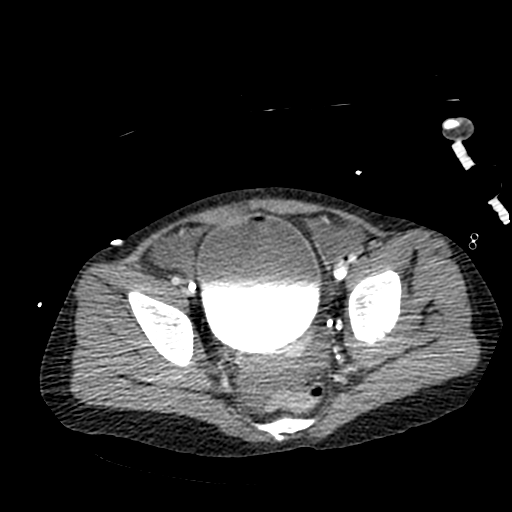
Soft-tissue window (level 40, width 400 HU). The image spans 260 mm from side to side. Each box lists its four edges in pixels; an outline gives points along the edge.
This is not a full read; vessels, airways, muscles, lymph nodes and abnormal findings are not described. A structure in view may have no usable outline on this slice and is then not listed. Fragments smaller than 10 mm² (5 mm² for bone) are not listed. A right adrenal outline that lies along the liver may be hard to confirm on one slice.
Axial CT image, 5-year-old female, contrast-enhanced.
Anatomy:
The urinary bladder is at outline (255, 213) (273, 216) (300, 232) (315, 256) (320, 280) (317, 308) (308, 327) (286, 345) (262, 353) (236, 349) (214, 336) (202, 304) (196, 262) (200, 243) (209, 232). Uterus and cervix at outline (308, 332) (312, 333) (312, 337) (307, 348) (301, 354) (275, 358) (267, 357) (267, 354) (288, 346). The rectum is at outline (320, 375) (325, 379) (326, 391) (323, 400) (317, 406) (310, 409) (299, 411) (289, 407) (280, 400) (280, 397) (288, 392) (299, 392) (304, 390). The bones are at outline (133, 291) (171, 306) (188, 318) (192, 327) (193, 350) (192, 356) (186, 365) (175, 364) (152, 345) (132, 310) (129, 294); outline (283, 418) (313, 420) (313, 422) (307, 427) (298, 429) (293, 432) (280, 432) (279, 434) (283, 437) (279, 440) (268, 431) (260, 429) (257, 425) (270, 424); outline (388, 270) (395, 272) (399, 277) (401, 293) (398, 318) (394, 326) (388, 332) (383, 333) (383, 339) (376, 340) (372, 344) (355, 336) (348, 310) (349, 298) (353, 289) (362, 280). Skin surface at outline (264, 186) (319, 192) (409, 220) (446, 236) (469, 255) (493, 297) (499, 314) (499, 330) (483, 372) (467, 398) (452, 411) (432, 421) (386, 437) (335, 449) (297, 448) (247, 457) (181, 453) (130, 439) (83, 433) (69, 427) (44, 397) (40, 368) (58, 313) (80, 269) (103, 248) (187, 204) (222, 192).